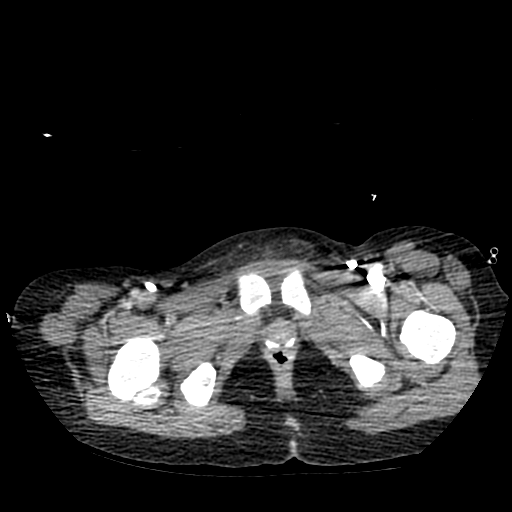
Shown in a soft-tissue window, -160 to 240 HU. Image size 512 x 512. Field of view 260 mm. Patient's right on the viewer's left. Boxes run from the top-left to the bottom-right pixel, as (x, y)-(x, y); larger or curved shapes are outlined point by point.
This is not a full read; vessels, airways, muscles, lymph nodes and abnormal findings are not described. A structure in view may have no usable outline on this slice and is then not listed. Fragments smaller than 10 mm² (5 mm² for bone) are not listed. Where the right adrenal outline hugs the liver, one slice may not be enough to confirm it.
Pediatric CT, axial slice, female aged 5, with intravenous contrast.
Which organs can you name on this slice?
Right proximal femur, uterus and cervix, urinary bladder, rectum and left proximal femur.
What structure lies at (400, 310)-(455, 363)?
Left proximal femur.
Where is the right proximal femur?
Outline (136, 339) (145, 339) (152, 342) (158, 351) (161, 396) (152, 404) (139, 404) (123, 399) (115, 395) (108, 384) (108, 375) (118, 350) (125, 343).
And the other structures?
- Uterus and cervix: (264, 335)-(294, 345)
- Urinary bladder: (268, 317)-(290, 333)
- Rectum: (269, 346)-(290, 370)
- Other bones: (180, 362)-(215, 407); (240, 274)-(270, 314); (281, 270)-(310, 314); (349, 353)-(384, 387)
- Outer skin contour: outline (278, 226) (305, 228) (343, 242) (360, 242) (400, 226) (426, 226) (464, 238) (487, 257) (505, 294) (505, 311) (499, 332) (473, 390) (453, 418) (424, 447) (387, 461) (342, 467) (322, 467) (296, 461) (258, 467) (160, 465) (126, 459) (92, 447) (81, 441) (60, 420) (36, 386) (12, 329) (16, 301) (33, 280) (66, 268) (166, 268) (180, 264) (235, 234)